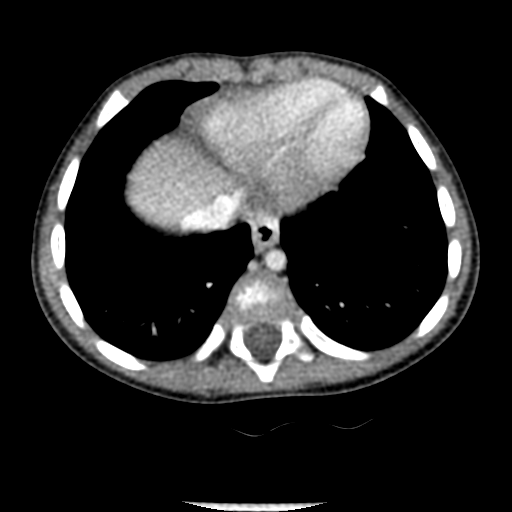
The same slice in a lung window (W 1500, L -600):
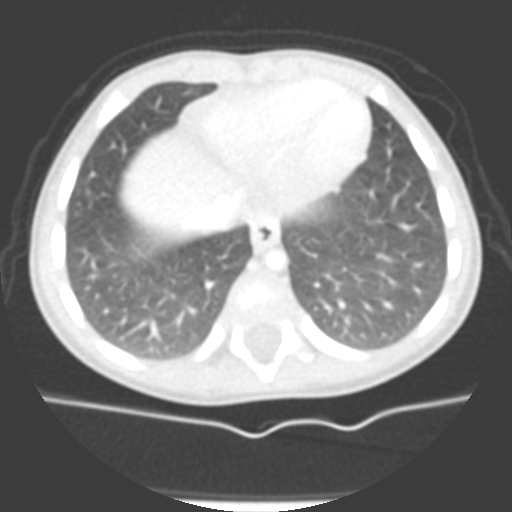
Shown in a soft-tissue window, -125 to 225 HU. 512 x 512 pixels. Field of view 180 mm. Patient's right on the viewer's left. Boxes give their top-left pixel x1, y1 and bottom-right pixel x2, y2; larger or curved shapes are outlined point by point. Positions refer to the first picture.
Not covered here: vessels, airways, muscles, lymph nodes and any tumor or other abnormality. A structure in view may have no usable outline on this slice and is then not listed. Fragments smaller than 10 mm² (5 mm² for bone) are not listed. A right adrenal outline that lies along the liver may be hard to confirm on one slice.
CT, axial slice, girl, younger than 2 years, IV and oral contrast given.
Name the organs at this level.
Right lung, liver, heart, vertebral canal, esophagus and left lung.
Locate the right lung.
Outline [161, 82, 212, 83, 216, 87, 188, 103, 172, 127, 150, 138, 139, 149, 123, 173, 119, 194, 122, 205, 145, 232, 153, 248, 246, 226, 252, 252, 231, 284, 204, 339, 185, 353, 165, 356, 152, 346, 146, 354, 131, 351, 100, 334, 84, 314, 66, 265, 68, 202, 84, 157, 113, 118, 144, 90] with a hole [152, 319, 159, 329, 158, 340, 148, 336, 148, 325, 137, 326, 143, 320]; area 31.7 cm².
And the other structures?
Liver: outline [164, 135, 179, 138, 220, 161, 245, 182, 255, 186, 260, 195, 247, 196, 237, 218, 216, 229, 180, 230, 143, 220, 128, 203, 128, 176, 145, 150]; area 10.8 cm²
Heart: outline [308, 78, 325, 78, 344, 84, 361, 98, 367, 111, 368, 133, 361, 155, 347, 171, 325, 187, 306, 195, 274, 193, 230, 164, 204, 141, 201, 120, 214, 105]; area 17.7 cm²
Vertebral canal: outline [256, 325, 268, 325, 278, 332, 279, 343, 272, 352, 260, 355, 252, 352, 247, 346, 245, 340, 246, 333, 250, 328]
Esophagus: x1=253 y1=221 x2=277 y2=245
Left lung: outline [369, 99, 397, 121, 426, 168, 435, 191, 446, 248, 443, 284, 421, 319, 396, 341, 381, 347, 364, 348, 326, 333, 300, 304, 290, 282, 290, 260, 282, 243, 282, 227, 321, 212, 328, 197, 337, 194, 343, 182, 366, 159, 372, 135]; area 30.0 cm²
Bone: x1=51 y1=225 x2=64 y2=267; x1=58 y1=160 x2=77 y2=208; x1=60 y1=285 x2=82 y2=326; x1=98 y1=91 x2=127 y2=125; x1=98 y1=341 x2=143 y2=369; x1=198 y1=325 x2=223 y2=358; x1=231 y1=329 x2=250 y2=360; x1=248 y1=362 x2=278 y2=381; x1=276 y1=322 x2=300 y2=358; x1=299 y1=353 x2=312 y2=361; outline [305, 316, 307, 316, 313, 325, 326, 337, 338, 344, 362, 353, 363, 357, 360, 359, 346, 359, 330, 355, 320, 350, 312, 343, 301, 328, 302, 319]; x1=371 y1=86 x2=386 y2=103; x1=409 y1=126 x2=435 y2=168; x1=419 y1=296 x2=447 y2=335; x1=438 y1=187 x2=455 y2=225; x1=448 y1=240 x2=461 y2=277
Body surface (skin): outline [289, 50, 337, 56, 374, 70, 396, 88, 444, 149, 469, 202, 478, 239, 477, 281, 463, 317, 444, 341, 413, 364, 377, 383, 337, 394, 232, 403, 191, 403, 147, 393, 103, 373, 77, 355, 56, 333, 40, 306, 33, 284, 31, 246, 36, 213, 59, 156, 105, 91, 144, 66, 194, 52, 254, 54]